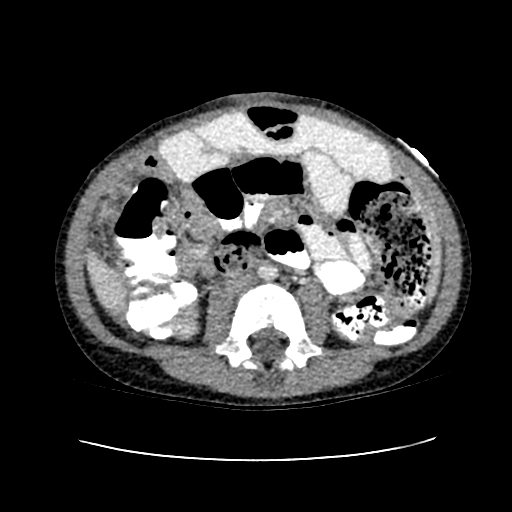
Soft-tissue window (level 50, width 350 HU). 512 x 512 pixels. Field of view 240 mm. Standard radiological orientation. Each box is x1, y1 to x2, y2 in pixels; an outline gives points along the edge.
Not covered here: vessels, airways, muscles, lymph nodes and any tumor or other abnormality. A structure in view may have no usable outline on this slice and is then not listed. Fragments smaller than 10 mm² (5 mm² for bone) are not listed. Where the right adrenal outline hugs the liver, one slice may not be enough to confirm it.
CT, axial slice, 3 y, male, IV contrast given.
Structures:
Liver: x1=86 y1=250 x2=125 y2=317
Large bowel: outline [148, 174, 162, 177, 178, 203, 179, 210, 170, 219, 176, 232, 177, 268, 195, 287, 198, 297, 176, 314, 172, 328, 174, 337, 167, 339, 153, 339, 127, 323, 127, 283, 116, 266, 109, 235, 109, 226, 117, 210, 137, 181]; x1=211 y1=228 x2=262 y2=276; outline [397, 172, 409, 176, 435, 216, 442, 242, 439, 284, 432, 301, 418, 312, 419, 327, 411, 339, 392, 346, 359, 345, 340, 337, 329, 319, 340, 298, 366, 290, 374, 269, 370, 249, 358, 225, 347, 213, 348, 194, 355, 180, 385, 183]
Small bowel: outline [253, 104, 283, 106, 344, 126, 377, 141, 394, 157, 398, 168, 390, 178, 379, 181, 355, 177, 345, 193, 343, 210, 356, 225, 372, 258, 371, 273, 364, 288, 332, 296, 308, 271, 268, 257, 262, 234, 248, 226, 231, 228, 211, 244, 208, 261, 216, 275, 212, 280, 192, 281, 181, 272, 178, 231, 172, 222, 181, 210, 181, 204, 163, 175, 156, 172, 137, 175, 134, 161, 140, 153, 170, 134]
Right kidney: x1=175 y1=304 x2=200 y2=339
Bone: outline [266, 284, 287, 290, 293, 296, 309, 342, 321, 350, 318, 354, 310, 355, 301, 367, 295, 363, 290, 369, 281, 366, 287, 358, 285, 351, 290, 339, 272, 322, 246, 338, 246, 345, 251, 352, 247, 361, 251, 362, 254, 368, 246, 367, 243, 361, 234, 366, 226, 354, 216, 351, 230, 335, 240, 299, 250, 290]
Body surface (skin): outline [246, 93, 309, 96, 359, 114, 419, 152, 438, 175, 459, 210, 471, 260, 469, 292, 461, 319, 445, 346, 426, 366, 385, 391, 355, 399, 318, 401, 267, 410, 239, 409, 165, 397, 135, 389, 109, 377, 89, 360, 68, 328, 56, 291, 55, 250, 64, 216, 88, 174, 114, 149, 151, 124, 215, 98]